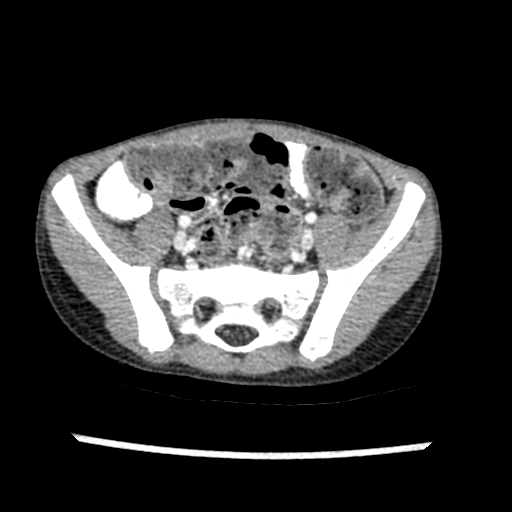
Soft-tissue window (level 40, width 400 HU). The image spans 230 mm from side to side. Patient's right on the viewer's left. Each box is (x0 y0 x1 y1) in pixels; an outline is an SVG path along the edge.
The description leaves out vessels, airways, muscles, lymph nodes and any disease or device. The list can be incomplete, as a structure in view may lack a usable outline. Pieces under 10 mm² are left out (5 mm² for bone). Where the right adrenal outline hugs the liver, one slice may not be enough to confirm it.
Pediatric CT, axial slice, male aged 6, with intravenous and oral contrast.
Structures:
[{"structure": "small intestine", "location": ["outline M231 132L245 133L244 159L241 168L226 178L222 187L233 196H256L263 206L255 237L250 243L230 248L211 262H202L195 255L193 218L160 207L147 190L132 180L122 155L141 146Z", "outline M288 142H298L306 145L301 155V171L308 195V198L306 200L297 195L292 187L291 178L293 154Z"]},
{"structure": "large intestine", "location": ["(95 161 153 221)", "outline M253 131L279 138L290 152V192L303 218V226L286 260L281 263L270 259L257 240L265 207L264 199L257 194L232 193L225 189L226 182L244 166L249 135Z", "outline M314 145L332 146L352 152L373 171L383 194V208L376 217L364 223L351 222L313 201L306 185L303 163L307 149Z"]},
{"structure": "skeleton", "location": ["outline M68 174L73 179L79 200L90 223L110 251L130 266L150 268L149 290L164 316L173 340L164 350L151 352L141 344L135 312L125 288L98 251L70 223L52 195L54 186Z", "outline M239 264L274 274L317 272L315 293L300 318L284 315L282 304L273 297H264L252 307L268 326L281 319L289 320L297 328L292 338L250 351H229L204 341L196 333L180 330L182 323L190 318L201 328L220 314L224 306L215 298L203 295L193 302L190 314L174 315L170 301L160 295L159 271H193Z with a hole M226 322L251 325L259 335L245 346H229L213 332Z", "outline M408 182L419 186L424 193V199L413 223L396 246L373 267L358 286L339 320L329 351L314 360L307 358L300 352V346L327 285L326 271L351 267L369 253L393 219Z"]},
{"structure": "outer skin contour", "location": ["outline M208 118H245L308 126L350 139L409 165L428 180L435 193L441 219L442 256L437 284L427 311L413 334L384 363L358 377L314 387L227 385L122 365L86 345L58 317L42 286L35 246L38 202L53 170L79 154L159 128Z"]}]